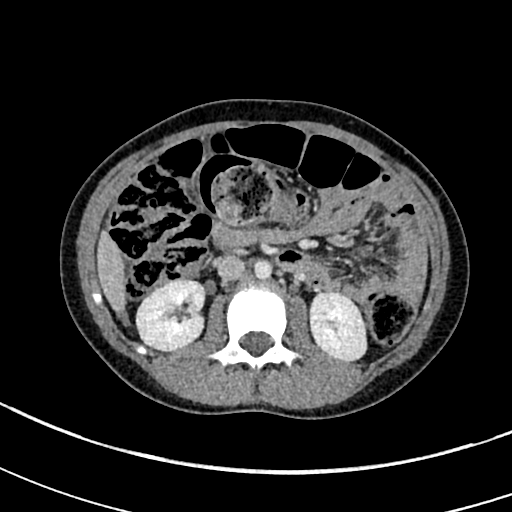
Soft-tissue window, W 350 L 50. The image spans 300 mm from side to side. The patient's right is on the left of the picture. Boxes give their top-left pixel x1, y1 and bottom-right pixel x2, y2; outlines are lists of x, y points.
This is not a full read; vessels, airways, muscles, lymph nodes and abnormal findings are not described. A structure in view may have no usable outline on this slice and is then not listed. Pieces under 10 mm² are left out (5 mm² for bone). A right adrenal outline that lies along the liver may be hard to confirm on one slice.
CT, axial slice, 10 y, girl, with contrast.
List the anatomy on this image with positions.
| Organ or tissue | Where |
|---|---|
| Liver | x1=96 y1=230 x2=125 y2=318 |
| Large bowel | outline [261, 122, 289, 124, 338, 138, 374, 159, 380, 165, 381, 173, 372, 182, 353, 190, 341, 186, 316, 189, 292, 170, 281, 169, 279, 174, 302, 189, 309, 199, 308, 210, 300, 221, 238, 227, 217, 218, 208, 243, 211, 258, 202, 273, 164, 282, 137, 302, 129, 302, 125, 298, 124, 258, 104, 227, 106, 212, 116, 193, 140, 166, 175, 143, 229, 126]; x1=365 y1=290 x2=415 y2=347 |
| Right kidney | outline [186, 279, 200, 283, 205, 291, 205, 301, 200, 310, 204, 318, 201, 335, 194, 341, 171, 351, 151, 347, 140, 338, 136, 329, 135, 313, 139, 303, 160, 286] |
| Small bowel | outline [385, 170, 407, 193, 423, 227, 427, 269, 417, 310, 407, 295, 386, 288, 370, 292, 361, 309, 343, 291, 310, 291, 305, 285, 304, 273, 286, 272, 273, 262, 279, 250, 290, 247, 317, 257, 338, 280, 354, 286, 361, 285, 371, 274, 391, 275, 398, 231, 395, 227, 384, 226, 384, 205, 376, 200, 360, 224, 348, 231, 307, 236, 287, 243, 257, 243, 222, 250, 216, 250, 212, 245, 216, 221, 237, 230, 298, 229, 305, 226, 318, 210, 319, 190, 341, 188, 354, 192, 373, 183] |
| Vertebral canal | x1=241 y1=331 x2=271 y2=354 |
| Left kidney | outline [322, 292, 341, 293, 347, 296, 359, 310, 367, 338, 367, 350, 360, 358, 354, 361, 335, 358, 324, 352, 314, 340, 309, 323, 309, 311, 312, 299] |
| Bone | outline [251, 287, 272, 292, 283, 302, 286, 321, 280, 343, 296, 355, 289, 364, 284, 360, 277, 363, 266, 362, 259, 367, 256, 364, 253, 367, 247, 362, 223, 364, 212, 356, 221, 351, 230, 340, 227, 314, 231, 301, 236, 294, 247, 291] with a hole [252, 329, 265, 331, 275, 340, 275, 345, 258, 358, 252, 357, 237, 342, 243, 334] |
| Body surface (skin) | outline [235, 98, 314, 102, 365, 120, 400, 143, 425, 165, 457, 213, 469, 257, 467, 294, 459, 321, 444, 346, 415, 377, 390, 396, 365, 409, 332, 419, 297, 419, 255, 411, 221, 415, 190, 415, 174, 411, 142, 395, 117, 375, 90, 346, 70, 315, 60, 279, 60, 242, 70, 205, 89, 175, 118, 147, 154, 124, 200, 104] |